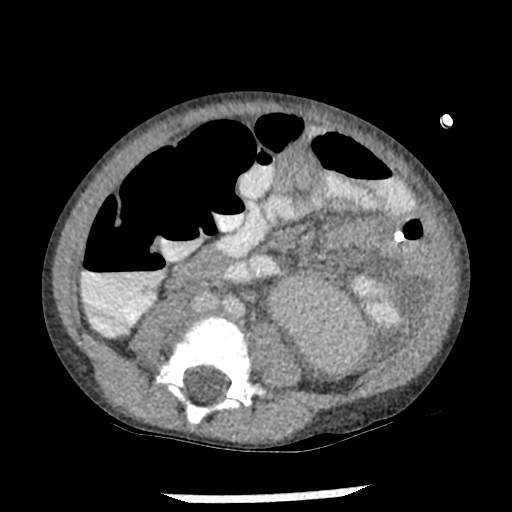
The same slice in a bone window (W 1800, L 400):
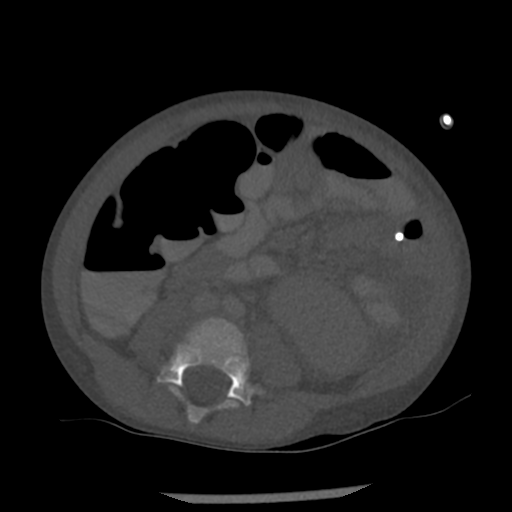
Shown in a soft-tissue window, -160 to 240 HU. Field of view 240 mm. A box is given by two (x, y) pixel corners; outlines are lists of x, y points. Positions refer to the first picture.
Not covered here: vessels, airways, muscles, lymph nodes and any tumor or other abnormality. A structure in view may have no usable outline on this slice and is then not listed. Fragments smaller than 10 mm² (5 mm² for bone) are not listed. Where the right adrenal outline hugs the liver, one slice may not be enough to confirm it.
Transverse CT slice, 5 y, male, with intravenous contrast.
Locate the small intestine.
Outline (268, 111) (299, 114) (345, 132) (368, 146) (393, 169) (423, 207) (435, 229) (441, 249) (442, 277) (432, 308) (399, 345) (364, 369) (359, 370) (371, 356) (375, 341) (370, 318) (342, 280) (346, 268) (331, 264) (318, 255) (324, 247) (323, 233) (330, 216) (328, 211) (311, 211) (278, 225) (256, 246) (257, 252) (270, 256) (285, 270) (283, 275) (252, 281) (202, 279) (176, 289) (166, 286) (168, 270) (173, 264) (190, 259) (205, 245) (233, 232) (244, 222) (248, 207) (239, 183) (258, 160) (259, 144) (253, 121).
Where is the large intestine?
Outline (217, 117) (243, 121) (257, 142) (254, 164) (236, 183) (245, 203) (243, 219) (233, 230) (207, 237) (197, 249) (166, 268) (155, 299) (128, 335) (118, 338) (99, 335) (86, 320) (79, 297) (84, 244) (98, 207) (117, 181) (144, 154); outline (296, 275) (319, 278) (336, 285) (364, 313) (371, 328) (372, 347) (367, 359) (356, 369) (340, 375) (318, 371) (273, 319) (270, 295) (274, 286) (283, 278).
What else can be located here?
- Bones: outline (210, 318) (221, 318) (234, 325) (242, 334) (249, 362) (246, 372) (248, 381) (263, 391) (261, 394) (253, 393) (248, 405) (237, 399) (236, 407) (220, 409) (216, 407) (229, 398) (226, 394) (232, 381) (213, 364) (201, 363) (184, 370) (183, 384) (176, 387) (183, 399) (169, 389) (170, 383) (157, 381) (157, 377) (161, 376) (157, 364) (167, 362) (174, 355) (178, 344) (189, 342) (186, 335) (195, 326); (187, 404)-(208, 423)
- Skin surface: outline (231, 91) (263, 91) (315, 100) (375, 126) (426, 168) (457, 216) (470, 266) (469, 293) (461, 326) (447, 357) (428, 385) (408, 406) (386, 419) (356, 431) (319, 436) (264, 451) (220, 449) (159, 437) (123, 423) (98, 406) (69, 374) (52, 344) (42, 307) (43, 264) (56, 222) (77, 186) (119, 139) (147, 119) (187, 100)